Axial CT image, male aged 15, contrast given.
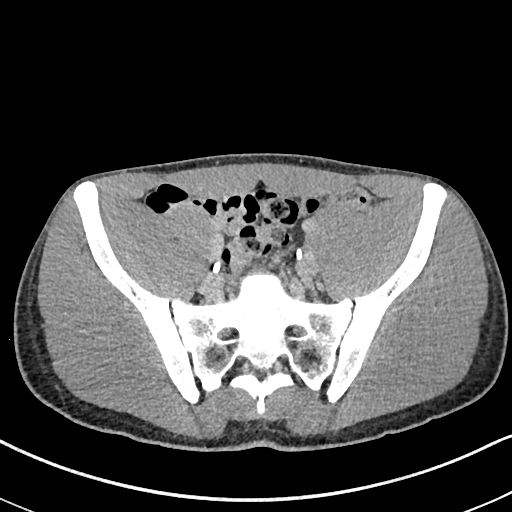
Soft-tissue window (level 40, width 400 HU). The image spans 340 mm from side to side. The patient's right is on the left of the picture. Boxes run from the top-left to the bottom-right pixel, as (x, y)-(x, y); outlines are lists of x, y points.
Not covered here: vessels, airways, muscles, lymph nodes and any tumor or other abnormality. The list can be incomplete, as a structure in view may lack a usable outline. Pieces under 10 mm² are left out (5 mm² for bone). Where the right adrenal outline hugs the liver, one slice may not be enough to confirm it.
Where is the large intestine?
At (143, 182)-(189, 214); outline (258, 188) (272, 190) (297, 202) (308, 197) (316, 197) (320, 201) (320, 206) (313, 214) (301, 216) (288, 229) (292, 240) (286, 247) (275, 247) (266, 258) (253, 258) (235, 283) (230, 285) (224, 279) (220, 261) (221, 252) (227, 243) (238, 236) (243, 226) (261, 223) (262, 205) (255, 195); (328, 187)-(371, 209).
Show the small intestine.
Outline (246, 193) (252, 194) (258, 201) (260, 205) (259, 219) (256, 222) (243, 223) (235, 234) (231, 236) (224, 233) (223, 226) (217, 220) (198, 210) (189, 202) (189, 200) (194, 198) (221, 199) (232, 194).
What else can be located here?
- Skeleton: outline (86, 181) (95, 184) (102, 225) (118, 263) (145, 290) (168, 298) (173, 320) (174, 299) (193, 306) (213, 305) (218, 301) (226, 303) (238, 297) (242, 281) (254, 274) (275, 276) (288, 296) (307, 303) (336, 304) (348, 298) (353, 312) (355, 298) (380, 287) (405, 259) (420, 220) (423, 187) (427, 183) (435, 183) (445, 190) (446, 197) (424, 266) (386, 308) (361, 367) (334, 402) (329, 400) (327, 392) (337, 367) (339, 345) (335, 349) (330, 373) (316, 390) (306, 384) (292, 368) (288, 356) (282, 353) (269, 367) (260, 367) (245, 355) (237, 355) (222, 375) (219, 386) (207, 391) (194, 371) (192, 353) (188, 351) (198, 392) (197, 400) (192, 403) (181, 394) (170, 377) (139, 310) (105, 276) (92, 255) (73, 197) (75, 189) with a hole (290, 324) (303, 326) (307, 334) (284, 340) (283, 331) with a hole (231, 326) (238, 330) (239, 339) (220, 340) (217, 333); outline (277, 373) (288, 375) (293, 383) (291, 385) (280, 386) (271, 393) (267, 394) (263, 399) (264, 410) (261, 413) (259, 413) (257, 410) (257, 396) (254, 398) (245, 389) (240, 387) (234, 387) (230, 384) (235, 377) (248, 374) (251, 374) (261, 383) (266, 380) (268, 376) (272, 376)
- Outer skin contour: outline (252, 152) (303, 154) (406, 170) (437, 178) (457, 192) (473, 212) (489, 242) (510, 307) (510, 340) (503, 363) (495, 381) (480, 398) (458, 411) (413, 429) (345, 447) (318, 451) (281, 451) (267, 447) (237, 451) (182, 451) (83, 427) (34, 395) (26, 385) (16, 359) (14, 307) (28, 256) (62, 195) (75, 182) (101, 172)